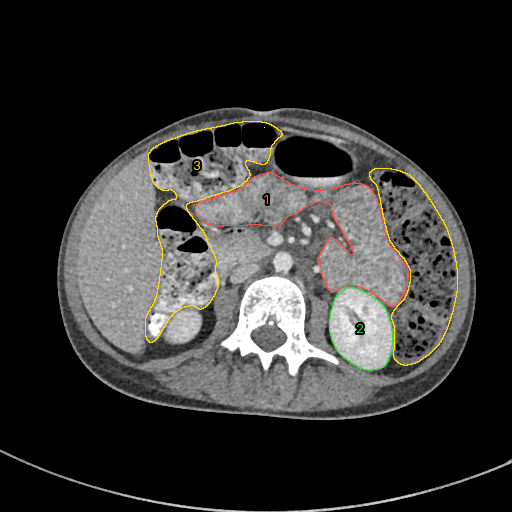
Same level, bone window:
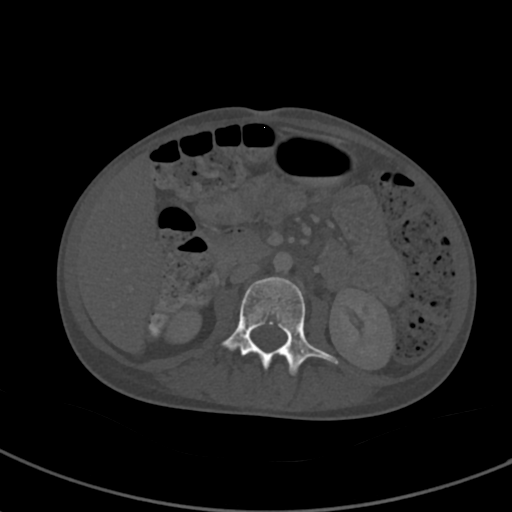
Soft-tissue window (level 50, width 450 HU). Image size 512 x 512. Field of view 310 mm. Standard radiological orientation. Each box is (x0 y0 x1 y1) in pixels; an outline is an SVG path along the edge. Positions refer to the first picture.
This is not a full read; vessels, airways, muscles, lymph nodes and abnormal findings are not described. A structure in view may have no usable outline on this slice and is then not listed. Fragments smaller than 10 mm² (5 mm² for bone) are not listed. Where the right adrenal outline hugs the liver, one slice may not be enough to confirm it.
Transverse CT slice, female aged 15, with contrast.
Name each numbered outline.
1: small bowel
2: left kidney
3: large bowel
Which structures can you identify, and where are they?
Liver: outline M142 154L146 155L148 176L154 191L153 220L160 260L153 298L143 315L141 350L135 354L111 341L88 313L78 288L77 260L82 232L99 195L121 169Z
Large bowel: outline M242 121L269 123L282 135L271 146L265 164L245 162L250 175L241 185L186 205L215 256L218 286L205 307H182L169 318L158 337L149 342L145 336V317L156 296L162 258L155 216L158 209L176 195L172 190H162L153 183L148 153L156 145L177 136Z; outline M374 168L400 170L420 185L447 228L456 261L457 291L447 329L428 355L407 365L398 363L393 357L391 314L407 292L410 270L389 240L378 190L369 176Z
Right kidney: (166 308 201 343)
Small bowel: outline M266 172L307 189H331L355 182L372 190L379 204L387 241L408 270L406 288L395 305H388L356 285H346L333 292L327 288L318 257L328 239L333 237L350 254L353 253L328 203L314 202L276 226L210 225L196 215L198 202L236 190L254 176Z
Duodenum: outline M232 227H245L254 230L271 251L260 261L246 263L235 268L223 279L220 275L218 260L208 239L207 232L211 228L225 230Z
Stomach: outline M294 133L320 136L344 147L356 158L355 171L344 182L325 188L305 186L279 173L272 162V149L280 139Z
Left kidney: outline M347 287H354L371 295L384 306L387 312L392 330V346L388 360L381 368L372 370L360 368L343 357L334 346L329 331L330 311L334 298Z
Bone: outline M272 276L285 278L298 287L305 305V338L314 347L333 356L338 362L336 364L310 356L298 366L293 375L282 355L274 354L265 369L257 353L242 355L238 347L231 350L222 345L237 327L246 290L255 281Z with a hole M264 323L277 325L287 336L284 344L270 352L260 349L250 338V332Z
Body surface (skin): outline M221 108L256 111L301 108L335 116L400 152L428 175L447 197L461 220L471 248L475 303L463 350L449 373L431 391L403 407L348 419H295L221 413L136 399L104 383L81 361L64 327L57 286L60 243L72 210L92 181L127 149L179 120Z